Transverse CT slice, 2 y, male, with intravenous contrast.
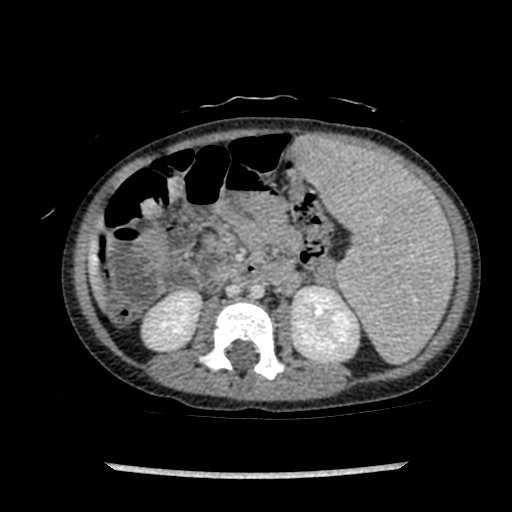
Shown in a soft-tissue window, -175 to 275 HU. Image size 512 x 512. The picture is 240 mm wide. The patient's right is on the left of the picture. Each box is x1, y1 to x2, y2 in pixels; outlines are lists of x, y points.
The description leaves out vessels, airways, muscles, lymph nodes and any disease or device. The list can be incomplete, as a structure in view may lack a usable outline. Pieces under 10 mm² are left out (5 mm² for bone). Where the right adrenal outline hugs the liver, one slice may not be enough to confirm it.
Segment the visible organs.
The liver is at outline [91, 240, 95, 242, 95, 260, 105, 294, 106, 306, 104, 308, 97, 302, 90, 282, 87, 254, 88, 244]; about 1.5 cm² on this slice. Large intestine at outline [155, 161, 165, 164, 175, 176, 177, 193, 170, 211, 163, 217, 117, 227, 108, 238, 108, 265, 115, 293, 126, 304, 144, 311, 137, 320, 121, 329, 107, 315, 107, 297, 97, 251, 99, 224, 106, 200, 117, 184, 134, 169]; outline [269, 131, 286, 131, 292, 135, 289, 148, 291, 162, 319, 198, 333, 225, 330, 251, 334, 261, 334, 279, 331, 283, 306, 279, 294, 270, 292, 259, 306, 237, 292, 220, 289, 189, 280, 172, 276, 170, 265, 175, 257, 173, 234, 161, 228, 152, 226, 143, 229, 139]; about 24.2 cm² on this slice. Small intestine: outline [214, 143, 224, 146, 234, 164, 263, 178, 283, 196, 288, 220, 301, 236, 289, 261, 300, 284, 286, 295, 272, 284, 251, 282, 242, 271, 220, 269, 203, 282, 201, 289, 182, 286, 164, 293, 147, 306, 130, 303, 119, 295, 115, 286, 110, 257, 112, 234, 127, 226, 167, 218, 178, 202, 179, 181, 175, 171, 164, 161, 164, 156, 179, 149]; about 41.6 cm² on this slice. Right kidney at outline [180, 289, 194, 290, 201, 297, 201, 311, 195, 331, 187, 344, 179, 349, 169, 352, 153, 351, 143, 343, 141, 338, 140, 329, 143, 318, 156, 303]; about 6.4 cm² on this slice. Duodenum at outline [226, 270, 233, 270, 238, 274, 242, 274, 244, 277, 242, 279, 236, 279, 227, 283, 216, 294, 208, 294, 206, 292, 206, 285, 208, 281, 219, 272]; about 1.1 cm² on this slice. Left kidney at outline [308, 285, 321, 285, 336, 292, 357, 319, 361, 334, 360, 344, 351, 359, 342, 362, 322, 362, 304, 357, 296, 350, 291, 335, 290, 308, 295, 293]; about 9.8 cm² on this slice. Spleen at outline [300, 136, 338, 140, 387, 156, 417, 177, 443, 210, 454, 252, 451, 292, 433, 332, 416, 355, 406, 362, 393, 363, 380, 353, 340, 289, 336, 268, 350, 251, 352, 231, 332, 213, 300, 171, 293, 153, 294, 141]; about 46.5 cm² on this slice. Skeleton at outline [237, 303, 253, 304, 261, 308, 271, 322, 273, 352, 276, 360, 283, 366, 283, 370, 272, 379, 256, 372, 255, 367, 260, 361, 260, 353, 251, 339, 237, 337, 223, 349, 223, 353, 230, 363, 230, 369, 223, 367, 214, 369, 200, 360, 215, 347, 213, 330, 216, 327, 217, 317, 224, 308]. Outer skin contour: outline [231, 117, 312, 118, 374, 128, 398, 138, 417, 151, 453, 188, 475, 229, 480, 252, 480, 287, 473, 320, 465, 338, 446, 366, 431, 380, 399, 397, 355, 406, 295, 413, 210, 411, 137, 389, 112, 374, 89, 352, 68, 315, 61, 279, 64, 244, 78, 207, 108, 171, 137, 150, 197, 124].